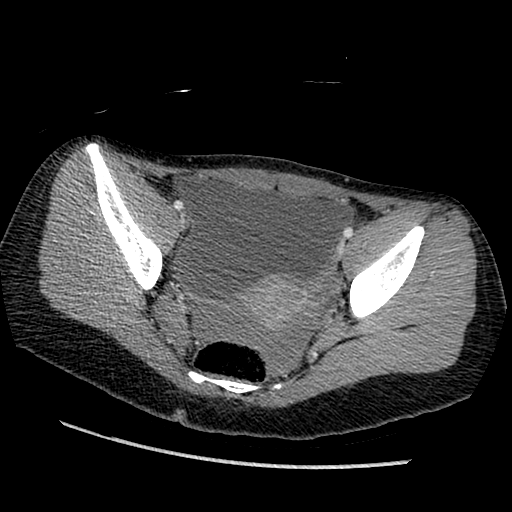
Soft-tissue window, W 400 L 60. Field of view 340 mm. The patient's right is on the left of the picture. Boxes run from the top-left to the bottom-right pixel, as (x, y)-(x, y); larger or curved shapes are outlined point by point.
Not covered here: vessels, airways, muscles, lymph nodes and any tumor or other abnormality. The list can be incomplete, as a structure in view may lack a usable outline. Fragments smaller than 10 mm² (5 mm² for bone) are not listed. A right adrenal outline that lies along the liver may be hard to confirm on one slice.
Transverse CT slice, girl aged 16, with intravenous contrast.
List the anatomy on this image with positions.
Urinary bladder: outline (187, 175) (248, 190) (274, 190) (288, 196) (344, 202) (352, 207) (353, 217) (342, 230) (328, 265) (311, 280) (303, 282) (273, 271) (228, 299) (198, 295) (184, 285) (175, 262) (189, 227) (184, 201) (177, 189) (179, 181)
Rectum: outline (221, 338) (235, 340) (256, 348) (267, 365) (267, 378) (261, 383) (250, 383) (196, 371) (191, 365) (195, 351) (203, 344)
Uterus and cervix: (245, 275)-(306, 328)
Skeleton: outline (89, 144) (97, 145) (129, 214) (144, 235) (161, 252) (160, 274) (148, 289) (143, 288) (128, 270) (129, 266) (124, 255) (105, 222) (99, 206) (93, 165) (86, 150); outline (189, 372) (195, 372) (209, 379) (228, 380) (238, 383) (249, 384) (257, 387) (253, 390) (237, 393) (234, 391) (230, 391) (221, 385) (206, 379) (201, 382) (196, 382) (190, 377) (188, 374); (274, 384)-(280, 388); outline (415, 226) (422, 227) (424, 234) (413, 267) (400, 288) (382, 306) (370, 314) (362, 318) (354, 315) (349, 299) (353, 279) (392, 248)
Outer skin contour: outline (86, 135) (105, 136) (168, 154) (251, 154) (281, 158) (368, 182) (437, 192) (455, 199) (469, 212) (483, 233) (497, 266) (505, 299) (495, 344) (473, 389) (465, 398) (445, 409) (344, 435) (301, 441) (215, 435) (144, 413) (22, 348) (14, 337) (1, 296) (1, 233) (39, 166) (67, 141)